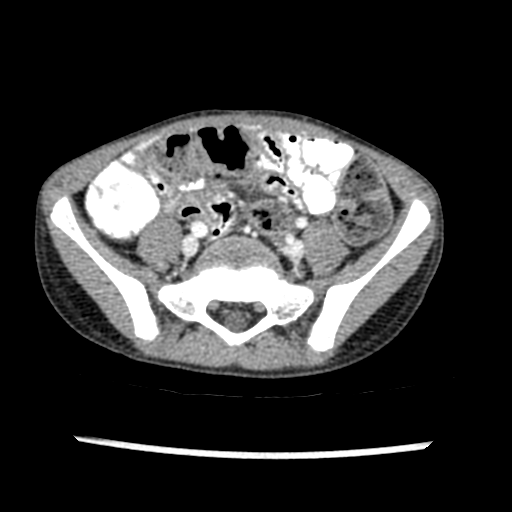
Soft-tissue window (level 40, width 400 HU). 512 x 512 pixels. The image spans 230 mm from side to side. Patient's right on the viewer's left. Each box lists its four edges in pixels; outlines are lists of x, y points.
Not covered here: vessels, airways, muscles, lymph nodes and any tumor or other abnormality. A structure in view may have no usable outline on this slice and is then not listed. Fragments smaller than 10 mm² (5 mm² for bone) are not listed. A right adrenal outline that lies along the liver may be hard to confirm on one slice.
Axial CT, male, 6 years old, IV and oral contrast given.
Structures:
Large intestine at outline (114, 160) (128, 164) (146, 178) (153, 186) (159, 203) (155, 217) (136, 235) (124, 241) (111, 239) (95, 227) (85, 199) (91, 181); outline (262, 200) (275, 200) (287, 207) (292, 214) (292, 223) (290, 228) (286, 233) (277, 238) (271, 238) (261, 233) (255, 228) (249, 219) (251, 207); outline (359, 154) (369, 158) (377, 167) (387, 189) (392, 211) (389, 227) (384, 234) (365, 245) (356, 246) (347, 243) (338, 233) (332, 219) (332, 209) (337, 198) (340, 173) (345, 163); 19.7 cm². Small intestine at outline (224, 122) (258, 124) (351, 146) (353, 152) (341, 165) (330, 208) (321, 213) (306, 213) (282, 195) (269, 195) (252, 187) (236, 187) (233, 190) (238, 202) (235, 227) (224, 237) (208, 241) (209, 229) (203, 221) (179, 218) (162, 211) (160, 196) (150, 178) (121, 157) (132, 146) (164, 132); 32.7 cm². Bones at outline (63, 197) (67, 198) (76, 223) (88, 243) (118, 271) (142, 284) (158, 330) (158, 333) (152, 339) (144, 339) (135, 334) (131, 314) (117, 287) (93, 259) (52, 221) (50, 216) (53, 207); outline (258, 265) (273, 270) (280, 280) (308, 288) (313, 299) (295, 319) (284, 324) (275, 323) (240, 344) (230, 345) (202, 323) (182, 318) (158, 297) (163, 286) (179, 284) (212, 267) (227, 266) (240, 270) with a hole (212, 299) (260, 301) (268, 313) (249, 330) (233, 333) (205, 312) (205, 307); outline (415, 199) (418, 199) (427, 208) (428, 223) (413, 240) (384, 264) (359, 290) (341, 319) (335, 332) (333, 345) (323, 351) (315, 350) (308, 343) (308, 339) (322, 311) (327, 291) (334, 285) (346, 284) (360, 278) (384, 256) (397, 237). The skin surface is at outline (250, 109) (292, 112) (332, 124) (406, 163) (435, 190) (443, 217) (442, 252) (425, 296) (409, 322) (389, 343) (354, 364) (320, 375) (291, 379) (246, 379) (151, 365) (116, 354) (74, 330) (48, 299) (36, 264) (36, 204) (48, 177) (73, 158) (151, 124) (197, 111).